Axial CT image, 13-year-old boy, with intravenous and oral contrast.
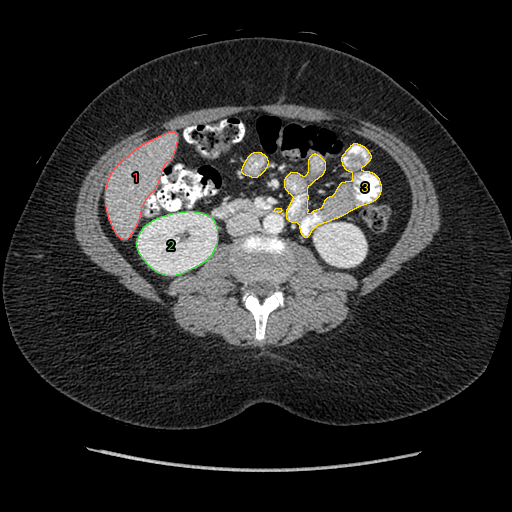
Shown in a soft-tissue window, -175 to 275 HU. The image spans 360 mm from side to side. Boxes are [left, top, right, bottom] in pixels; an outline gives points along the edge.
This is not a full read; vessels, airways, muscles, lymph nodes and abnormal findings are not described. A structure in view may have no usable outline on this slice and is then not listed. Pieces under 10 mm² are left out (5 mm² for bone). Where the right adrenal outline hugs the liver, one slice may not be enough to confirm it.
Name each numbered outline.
1: liver
2: right kidney
3: small intestine
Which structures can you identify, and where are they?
Liver at outline 168,132 177,134 173,156 164,165 154,191 145,200 132,233 127,239 122,239 112,228 106,211 105,189 108,178 113,169 132,151. The duodenum is at outline 238,198 246,198 250,200 260,210 270,209 271,211 261,216 258,216 250,211 242,210 224,219 217,218 212,214 212,210 215,208. Small intestine: [241, 152, 268, 177]; [274, 208, 282, 212]; outline 353,143 364,146 371,155 370,160 361,169 372,172 379,178 381,184 379,196 337,218 317,225 307,237 304,237 299,225 286,218 286,209 293,197 284,187 285,177 290,172 304,176 308,171 308,159 314,153 325,161 323,174 307,188 307,212 310,213 320,208 341,182 352,179 352,173 344,168 341,157. Large intestine: outline 172,162 182,163 191,168 196,168 205,163 211,164 220,172 222,184 214,194 196,200 191,208 173,211 161,208 156,215 148,217 143,212 145,203 160,189 164,169; [182, 117, 244, 159]; outline 260,114 272,114 286,121 330,128 343,141 343,151 334,157 325,157 317,152 312,152 306,159 296,161 280,153 267,153 260,146 254,128 254,121; [361, 204, 390, 233]. The right kidney is at outline 186,211 200,212 214,220 217,228 215,248 204,262 183,273 176,275 159,273 152,269 139,254 136,246 138,235 152,220 167,214. Left kidney at [313, 222, 367, 268]. Bones at [243, 237, 284, 253]; outline 275,292 281,293 283,299 282,304 273,309 268,314 263,337 261,339 258,339 255,336 255,320 253,314 245,305 244,297 246,297 247,295 252,295 257,299 258,303 262,305 265,300. Skin surface at outline 244,37 306,40 342,50 398,82 439,119 474,168 509,227 510,294 495,344 479,376 443,405 392,423 342,427 312,421 276,405 259,403 202,429 156,431 113,421 65,398 38,374 18,347 1,295 1,268 18,220 45,163 63,135 100,92 137,66 198,44.